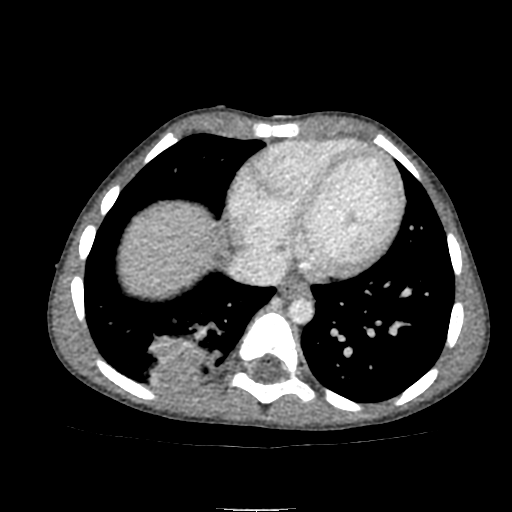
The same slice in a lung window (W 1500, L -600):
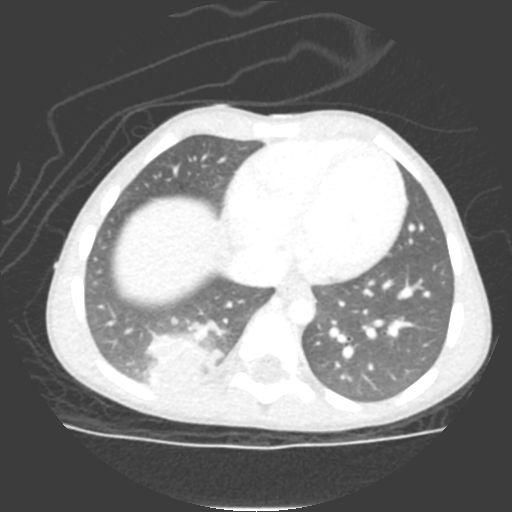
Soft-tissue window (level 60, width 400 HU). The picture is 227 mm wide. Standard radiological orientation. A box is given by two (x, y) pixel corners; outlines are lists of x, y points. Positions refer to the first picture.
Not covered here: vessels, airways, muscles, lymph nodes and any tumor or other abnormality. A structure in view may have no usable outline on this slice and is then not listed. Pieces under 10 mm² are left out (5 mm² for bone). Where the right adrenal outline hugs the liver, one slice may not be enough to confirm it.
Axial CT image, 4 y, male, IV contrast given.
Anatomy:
Spinal canal: (253, 355)-(282, 383)
Right lung: outline (199, 132) (228, 138) (258, 139) (264, 142) (264, 146) (236, 172) (219, 218) (214, 218) (202, 205) (179, 199) (160, 200) (135, 215) (118, 247) (118, 279) (128, 294) (150, 300) (172, 297) (214, 270) (243, 284) (273, 286) (276, 292) (256, 312) (235, 347) (218, 364) (216, 360) (220, 353) (217, 350) (210, 352) (199, 343) (207, 334) (208, 324) (197, 326) (194, 332) (185, 336) (156, 336) (148, 348) (155, 360) (147, 380) (139, 382) (110, 365) (94, 344) (84, 310) (85, 263) (96, 232) (123, 187) (161, 152) (184, 136)
Left lung: outline (400, 165) (423, 187) (443, 227) (453, 270) (453, 304) (443, 348) (435, 362) (418, 379) (388, 399) (353, 401) (316, 378) (304, 356) (300, 337) (316, 313) (312, 285) (340, 282) (361, 274) (388, 251) (398, 235) (408, 202) with a hole (406, 285) (413, 288) (412, 294) (399, 298) with a hole (396, 319) (408, 321) (411, 325) (402, 326) (396, 336) (391, 336) (387, 327) with a hole (333, 327) (346, 337) (344, 342) (329, 334)
Heart: outline (340, 137) (374, 146) (384, 152) (397, 169) (403, 189) (403, 209) (386, 248) (359, 271) (325, 281) (274, 273) (249, 263) (230, 235) (226, 214) (228, 195) (240, 169) (254, 155) (280, 142)
Esophagus: (280, 280)-(308, 299)
Liver: outline (163, 201) (182, 201) (202, 207) (222, 226) (228, 254) (222, 262) (209, 268) (178, 293) (154, 299) (125, 288) (118, 272) (118, 256) (130, 222) (146, 208)
Bones: (71, 276)-(83, 319); (79, 225)-(95, 259); outline (98, 360) (102, 361) (119, 374) (139, 384) (151, 392) (154, 396) (151, 399) (145, 399) (126, 391) (103, 374) (98, 367); (101, 186)-(119, 214); outline (170, 135) (172, 135) (176, 139) (176, 141) (163, 149) (148, 161) (145, 161) (146, 156) (149, 152); outline (270, 312) (279, 314) (289, 325) (297, 353) (294, 375) (313, 392) (314, 396) (310, 400) (304, 401) (296, 394) (283, 394) (273, 401) (262, 402) (248, 391) (232, 385) (232, 380) (238, 373) (244, 373) (256, 383) (264, 385) (279, 383) (291, 378) (291, 372) (285, 368) (284, 362) (272, 353) (267, 352) (249, 360) (243, 359) (240, 355) (244, 339) (254, 322); (254, 125)-(298, 137); (326, 390)-(360, 411); outline (377, 136) (379, 136) (392, 146) (408, 162) (417, 173) (418, 177) (415, 176) (389, 152) (375, 143) (374, 140); outline (433, 369) (437, 371) (437, 374) (434, 380) (427, 388) (414, 398) (402, 404) (396, 404) (396, 402) (403, 393) (410, 386); (448, 234)-(461, 274); (448, 303)-(463, 346)
Skin surface: outline (209, 107) (228, 107) (262, 115) (358, 114) (385, 126) (418, 156) (451, 204) (487, 305) (487, 348) (478, 367) (466, 381) (431, 405) (392, 421) (336, 431) (294, 431) (198, 423) (155, 415) (93, 389) (66, 368) (50, 338) (48, 301) (58, 261) (78, 217) (107, 177) (147, 138) (171, 120)